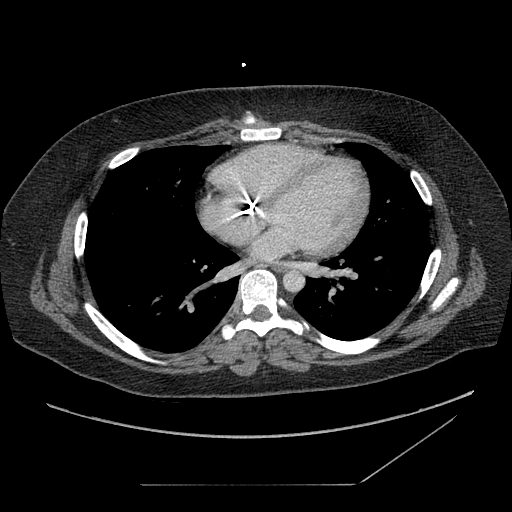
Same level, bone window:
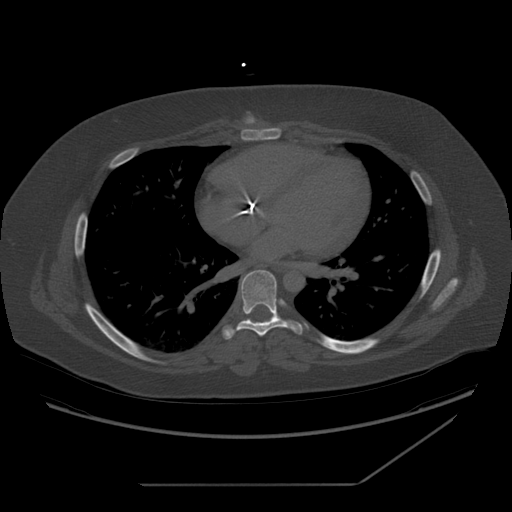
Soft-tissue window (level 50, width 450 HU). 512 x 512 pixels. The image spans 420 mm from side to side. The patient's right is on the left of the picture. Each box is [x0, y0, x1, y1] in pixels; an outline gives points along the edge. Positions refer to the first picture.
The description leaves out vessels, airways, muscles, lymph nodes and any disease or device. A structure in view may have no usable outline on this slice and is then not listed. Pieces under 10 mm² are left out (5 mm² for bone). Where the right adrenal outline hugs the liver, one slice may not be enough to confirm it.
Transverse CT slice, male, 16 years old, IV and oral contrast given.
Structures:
Spinal canal: [254, 305, 268, 320]
Right lung: outline 170,146 226,147 204,168 195,189 193,206 203,230 237,256 235,261 194,287 178,308 185,308 191,314 197,293 232,278 237,279 237,290 223,316 197,344 183,351 167,353 131,339 102,312 88,278 84,250 90,207 108,174 143,152
Left lung: outline 347,142 376,148 409,176 425,205 429,238 429,254 411,298 387,324 359,339 338,339 323,333 294,306 294,298 309,278 326,278 332,282 326,296 332,304 336,293 344,289 341,280 358,278 352,267 343,265 346,261 343,257 337,260 337,267 326,264 352,243 370,212 370,179 362,162 344,146 with a hole 377,255 383,257 375,262 373,258
Heart: outline 258,142 340,149 361,164 369,182 369,208 359,231 340,253 318,261 242,258 204,230 195,209 196,188 202,173 230,150
Esophagus: [273, 265, 282, 271]
Skeleton: [74, 214, 87, 255]; outline 87,304 94,308 119,332 132,341 137,348 149,359 141,359 136,357 115,344 93,321 86,310; outline 132,148 135,148 137,150 132,157 114,167 110,166 111,161 118,154; [222, 326, 234, 339]; outline 254,270 265,270 273,276 276,283 275,297 283,301 282,304 276,304 277,314 283,320 291,320 301,324 302,330 300,333 288,327 273,327 262,335 259,335 251,329 236,329 237,325 243,320 249,319 252,322 263,322 269,320 273,315 269,309 261,303 257,304 248,313 245,313 242,308 243,301 240,284 244,276; [242, 128, 280, 139]; [322, 336, 376, 353]; outline 412,172 416,172 424,182 431,197 431,201 429,203 427,203 422,198 417,189 411,177; outline 436,250 438,250 440,253 439,264 432,282 427,290 422,294 422,277 430,255; outline 454,278 457,280 457,284 452,292 439,305 434,307 434,301 448,283
Outer skin contour: outline 272,84 352,86 411,98 439,112 468,142 497,183 510,222 510,290 495,340 487,347 468,351 434,367 355,387 259,397 185,399 132,395 78,375 21,345 12,332 1,290 1,220 10,198 40,157 78,124 130,102 199,88